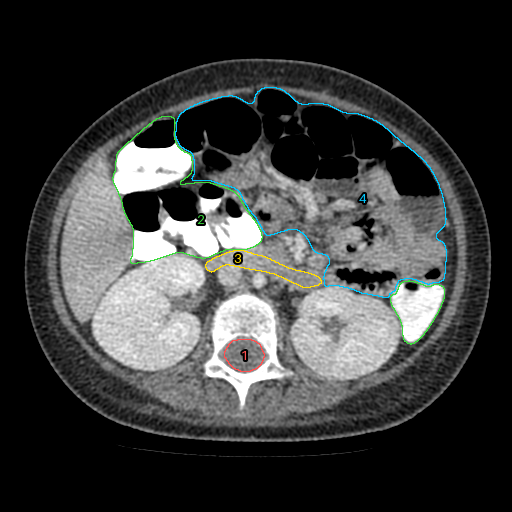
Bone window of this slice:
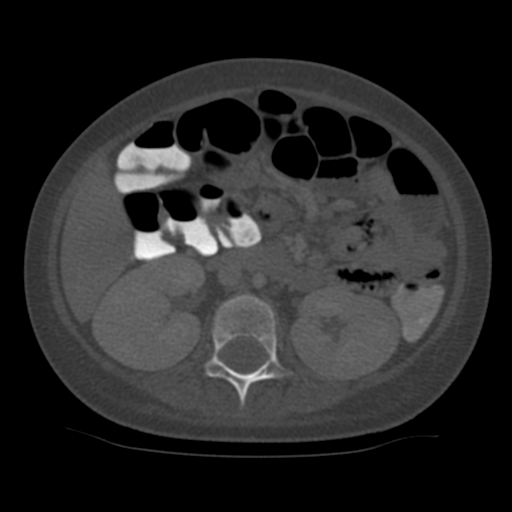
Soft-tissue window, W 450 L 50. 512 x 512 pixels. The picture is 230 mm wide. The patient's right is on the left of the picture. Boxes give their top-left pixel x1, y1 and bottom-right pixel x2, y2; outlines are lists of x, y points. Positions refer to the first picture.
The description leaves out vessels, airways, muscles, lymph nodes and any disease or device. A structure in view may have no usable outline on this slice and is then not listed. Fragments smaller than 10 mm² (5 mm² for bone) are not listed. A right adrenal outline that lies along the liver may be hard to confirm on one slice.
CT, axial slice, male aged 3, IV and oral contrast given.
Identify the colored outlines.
1: spinal canal
2: large intestine
3: duodenum
4: small intestine
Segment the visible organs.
[{"structure": "liver", "location": ["outline [101, 159, 105, 161, 107, 179, 131, 230, 131, 246, 124, 267, 98, 296, 91, 317, 81, 323, 73, 314, 62, 286, 61, 238, 78, 186]"]},
{"structure": "right kidney", "location": ["outline [176, 256, 196, 260, 206, 274, 205, 282, 196, 292, 181, 295, 171, 302, 174, 310, 192, 313, 199, 318, 201, 332, 197, 343, 183, 360, 170, 368, 146, 372, 125, 367, 106, 354, 92, 335, 90, 325, 96, 306, 106, 290, 128, 270]"]},
{"structure": "large intestine", "location": ["outline [161, 116, 174, 118, 175, 141, 191, 155, 191, 173, 180, 183, 210, 182, 234, 191, 261, 231, 262, 238, 258, 244, 247, 249, 226, 249, 205, 258, 176, 252, 150, 261, 130, 262, 133, 229, 112, 180, 116, 154, 144, 127]", "outline [408, 280, 426, 286, 439, 284, 444, 288, 444, 298, 433, 321, 424, 334, 411, 344, 404, 341, 400, 320, 390, 302, 390, 296, 396, 292, 399, 284]"]},
{"structure": "small intestine", "location": ["outline [264, 87, 280, 88, 302, 104, 323, 103, 343, 112, 372, 118, 426, 162, 439, 184, 445, 207, 445, 224, 436, 234, 446, 249, 443, 280, 427, 284, 411, 278, 401, 279, 388, 297, 338, 285, 325, 286, 323, 276, 329, 259, 315, 252, 301, 232, 288, 229, 266, 235, 236, 189, 210, 180, 192, 180, 193, 156, 179, 145, 175, 136, 179, 114, 194, 104, 221, 96, 232, 95, 251, 103, 257, 91]"]},
{"structure": "duodenum", "location": ["outline [233, 250, 244, 250, 262, 255, 289, 268, 314, 274, 320, 278, 321, 283, 310, 287, 302, 287, 273, 273, 228, 264, 211, 272, 206, 269, 205, 264, 207, 261]"]},
{"structure": "spinal canal", "location": ["outline [237, 339, 251, 339, 260, 344, 264, 353, 264, 357, 261, 364, 257, 368, 250, 371, 240, 371, 233, 368, 228, 363, 224, 357, 224, 351, 232, 340]"]},
{"structure": "left kidney", "location": ["outline [329, 287, 376, 298, 391, 309, 399, 322, 399, 339, 391, 356, 381, 366, 360, 377, 337, 379, 316, 373, 304, 364, 292, 345, 290, 328, 298, 316, 302, 298, 309, 292]"]},
{"structure": "bones", "location": ["outline [242, 294, 254, 296, 271, 308, 275, 320, 277, 361, 294, 373, 291, 378, 283, 375, 251, 383, 243, 405, 240, 404, 237, 390, 225, 378, 208, 375, 202, 377, 197, 373, 214, 353, 212, 330, 217, 310, 224, 302] with a hole [250, 334, 263, 345, 269, 358, 252, 372, 234, 371, 218, 358, 217, 353, 237, 335]"]},
{"structure": "skin surface", "location": ["outline [244, 58, 314, 62, 344, 70, 383, 88, 417, 112, 439, 133, 465, 167, 481, 200, 489, 231, 491, 269, 487, 305, 478, 336, 460, 371, 445, 390, 419, 413, 391, 428, 341, 439, 285, 443, 200, 441, 147, 433, 108, 419, 77, 397, 58, 376, 36, 337, 26, 300, 26, 240, 36, 200, 56, 163, 95, 120, 138, 90, 201, 64]"]}]